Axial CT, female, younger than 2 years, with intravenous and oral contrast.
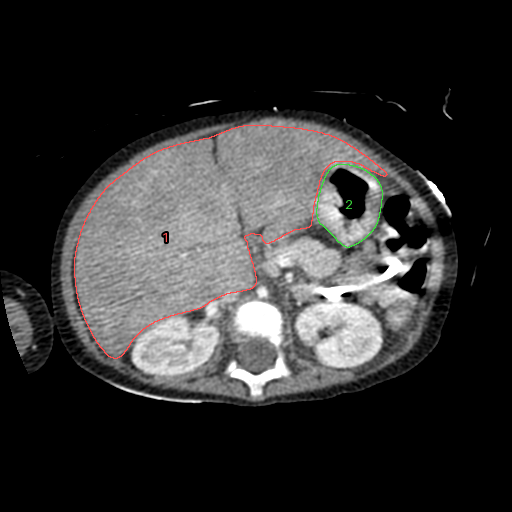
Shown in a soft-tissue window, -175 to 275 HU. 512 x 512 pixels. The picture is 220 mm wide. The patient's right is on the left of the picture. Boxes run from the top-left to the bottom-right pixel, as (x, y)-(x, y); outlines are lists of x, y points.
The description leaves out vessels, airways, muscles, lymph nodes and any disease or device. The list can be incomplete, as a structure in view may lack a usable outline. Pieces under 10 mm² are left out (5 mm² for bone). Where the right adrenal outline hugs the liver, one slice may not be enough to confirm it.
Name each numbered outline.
1: liver
2: stomach
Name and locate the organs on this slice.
| Structure | Location |
|---|---|
| Spinal canal | outline (251, 338) (261, 338) (266, 340) (273, 347) (273, 359) (271, 363) (263, 369) (247, 369) (242, 366) (238, 361) (238, 347) (243, 342) |
| Liver | outline (243, 125) (294, 127) (329, 134) (357, 149) (387, 174) (380, 175) (351, 161) (331, 163) (319, 181) (309, 227) (295, 229) (269, 243) (265, 243) (259, 234) (251, 233) (244, 237) (256, 276) (252, 288) (227, 293) (200, 308) (155, 321) (132, 340) (121, 356) (108, 356) (84, 319) (75, 286) (75, 251) (90, 209) (110, 183) (150, 154) |
| Stomach | outline (336, 164) (349, 164) (366, 170) (377, 179) (382, 190) (381, 207) (375, 227) (364, 239) (349, 247) (338, 242) (319, 223) (316, 214) (318, 195) (324, 177) |
| Pancreas | outline (304, 235) (311, 236) (338, 250) (342, 256) (342, 262) (339, 268) (324, 279) (313, 279) (292, 258) (284, 256) (277, 262) (281, 275) (277, 278) (267, 275) (262, 264) (268, 253) (276, 246) |
| Small intestine | outline (368, 238) (375, 240) (375, 251) (378, 254) (398, 259) (403, 263) (400, 272) (376, 295) (375, 305) (367, 305) (350, 298) (315, 300) (304, 304) (294, 299) (291, 292) (294, 285) (331, 278) (344, 264) (344, 255) |
| Large intestine | outline (397, 191) (406, 192) (427, 226) (431, 235) (431, 258) (425, 286) (415, 309) (405, 325) (399, 331) (392, 332) (384, 325) (377, 298) (403, 272) (405, 263) (396, 256) (380, 253) (377, 250) (377, 236) (384, 198) |
| Right kidney | outline (175, 316) (185, 316) (190, 322) (206, 321) (219, 329) (219, 339) (211, 356) (203, 364) (176, 375) (150, 374) (138, 369) (131, 361) (132, 349) (138, 337) (148, 328) |
| Left kidney | outline (324, 302) (353, 303) (372, 313) (381, 326) (382, 336) (381, 347) (373, 357) (348, 368) (335, 368) (316, 358) (313, 349) (298, 337) (294, 322) (304, 308) |
| Bones | outline (280, 355) (288, 373) (286, 375) (275, 377) (264, 382) (259, 386) (261, 392) (256, 395) (252, 394) (250, 386) (244, 380) (237, 377) (232, 377) (228, 371) (230, 364) (234, 362) (237, 368) (242, 369) (256, 376) (269, 369) (272, 369) (275, 366) (276, 361); outline (248, 302) (264, 302) (276, 308) (279, 312) (281, 319) (279, 335) (281, 339) (277, 345) (275, 345) (266, 336) (262, 336) (260, 334) (251, 335) (238, 329) (238, 326) (235, 322) (237, 315) (236, 313) (239, 308) |
| Skin surface | outline (267, 107) (313, 109) (348, 122) (417, 170) (442, 195) (455, 237) (457, 277) (443, 328) (430, 352) (404, 373) (365, 389) (324, 399) (259, 406) (174, 402) (137, 395) (99, 379) (59, 351) (39, 363) (27, 361) (16, 344) (1, 304) (1, 279) (13, 277) (33, 284) (46, 280) (61, 218) (88, 177) (121, 147) (159, 128) (205, 114) |